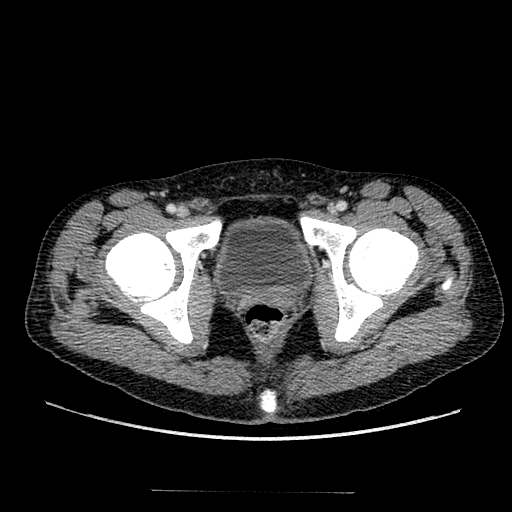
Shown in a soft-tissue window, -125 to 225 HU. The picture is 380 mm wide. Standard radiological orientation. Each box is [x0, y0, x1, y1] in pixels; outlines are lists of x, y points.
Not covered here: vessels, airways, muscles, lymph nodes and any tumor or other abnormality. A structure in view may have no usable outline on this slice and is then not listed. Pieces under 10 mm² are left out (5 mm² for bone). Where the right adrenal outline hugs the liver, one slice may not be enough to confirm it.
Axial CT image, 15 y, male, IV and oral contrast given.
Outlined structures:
- Urinary bladder: outline 241,220 285,223 298,230 312,273 311,284 305,291 288,293 267,290 246,295 225,292 219,288 215,269 220,246 229,226
- Rectum: outline 255,303 266,303 281,306 287,311 288,314 288,319 275,344 272,348 265,352 257,346 242,321 242,313 244,309
- Right femoral head: outline 137,233 148,233 158,238 168,248 174,268 173,278 168,288 158,297 144,302 128,298 105,268 105,260 111,249 123,238
- Left femoral head: outline 377,228 386,228 405,236 418,249 417,264 404,285 399,290 386,295 362,288 352,275 349,264 349,254 357,239 364,233; outline 450,269 453,270 454,274 453,282 451,287 447,291 444,291 441,289 440,286 447,272
- Other bones: outline 214,221 221,224 218,239 212,247 205,248 198,254 188,293 187,317 192,339 188,343 180,342 159,320 143,313 141,307 161,295 165,296 175,291 183,279 184,268 181,255 172,247 165,235 173,230 209,224; outline 268,392 272,393 274,397 273,400 275,404 272,411 267,411 262,407 262,397; outline 303,217 349,226 356,231 355,237 344,250 342,261 344,279 347,284 352,284 359,290 363,289 376,294 382,301 382,306 364,319 350,340 339,341 335,337 339,319 339,302 333,282 331,260 325,248 318,244 310,245 306,241 301,224
- Skin surface: outline 260,158 299,160 346,172 416,176 454,196 468,211 481,234 501,291 503,316 497,337 488,351 407,397 375,411 302,425 239,427 168,411 140,401 67,365 32,340 26,329 25,312 38,252 48,227 68,204 88,192 113,184 165,178 212,164